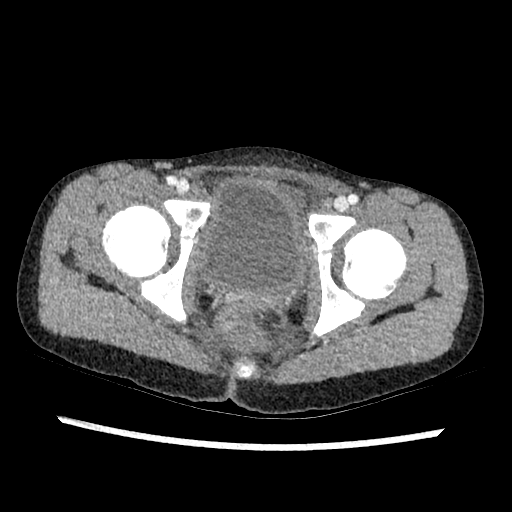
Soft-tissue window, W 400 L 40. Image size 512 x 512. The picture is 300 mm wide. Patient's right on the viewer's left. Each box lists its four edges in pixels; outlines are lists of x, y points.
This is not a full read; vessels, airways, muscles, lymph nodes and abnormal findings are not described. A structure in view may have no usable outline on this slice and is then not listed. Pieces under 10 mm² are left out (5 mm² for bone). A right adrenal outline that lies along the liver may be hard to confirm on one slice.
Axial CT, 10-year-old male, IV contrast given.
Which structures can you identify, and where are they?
Right femoral head at outline (133, 206) (142, 206) (156, 211) (169, 229) (165, 260) (159, 269) (147, 275) (130, 275) (120, 270) (106, 253) (103, 244) (104, 229) (108, 221) (119, 211). Urinary bladder: outline (239, 178) (258, 180) (274, 187) (287, 198) (295, 212) (303, 241) (304, 270) (300, 281) (289, 289) (273, 293) (235, 291) (210, 281) (202, 273) (201, 257) (214, 218) (216, 192) (223, 183). The rectum is at left=214, top=304, right=269, bottom=352. Left femoral head: outline (374, 229) (392, 236) (401, 246) (405, 256) (405, 266) (395, 287) (381, 297) (367, 297) (355, 292) (346, 283) (343, 274) (346, 245) (358, 233). The other bones are at outline (172, 199) (207, 202) (210, 206) (205, 221) (196, 230) (192, 238) (194, 242) (184, 270) (181, 289) (185, 318) (179, 321) (146, 299) (141, 291) (142, 282) (153, 279) (161, 273) (166, 273) (179, 258) (182, 229) (164, 205) (165, 201); left=240, top=366, right=251, bottom=376; outline (312, 214) (342, 215) (355, 220) (355, 223) (328, 250) (332, 256) (330, 275) (340, 289) (364, 304) (357, 317) (321, 335) (314, 332) (320, 316) (321, 283) (317, 244) (311, 236) (308, 226) (309, 217). Skin surface at outline (244, 146) (298, 152) (353, 174) (408, 186) (448, 205) (469, 233) (483, 288) (481, 327) (465, 357) (432, 379) (367, 401) (337, 409) (270, 415) (230, 403) (202, 403) (163, 395) (123, 379) (78, 367) (45, 351) (32, 340) (18, 312) (18, 273) (36, 213) (59, 181) (76, 170) (104, 162) (179, 158).